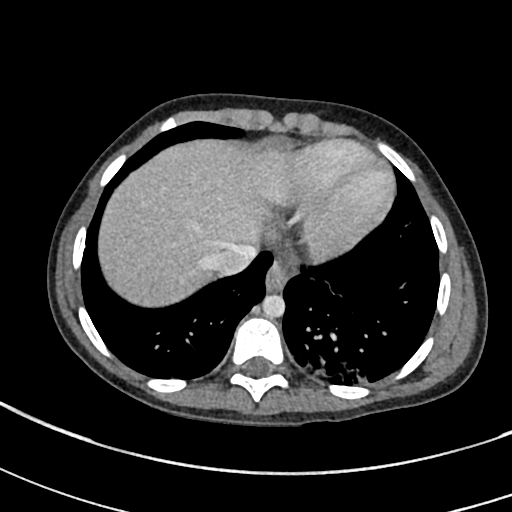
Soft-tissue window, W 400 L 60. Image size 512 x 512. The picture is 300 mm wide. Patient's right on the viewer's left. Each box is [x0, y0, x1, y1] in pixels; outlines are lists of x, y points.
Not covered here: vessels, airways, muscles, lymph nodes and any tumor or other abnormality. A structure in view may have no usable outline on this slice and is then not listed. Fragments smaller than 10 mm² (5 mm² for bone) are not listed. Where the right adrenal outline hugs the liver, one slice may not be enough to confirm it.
CT, axial slice, 10 y, girl, with contrast.
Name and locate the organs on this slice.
| Label | Position |
|---|---|
| Right lung | outline 191,122 226,126 237,129 240,134 176,141 129,171 111,190 103,206 95,238 97,265 105,285 131,306 162,310 187,300 223,278 243,272 262,252 269,253 272,259 263,278 263,296 237,322 223,356 214,367 196,377 183,378 173,372 168,377 153,377 127,365 102,338 84,302 82,259 87,247 88,229 109,182 130,158 159,134 with a hole 189,329 194,333 190,342 195,351 183,340 |
| Liver | outline 197,139 237,139 262,153 248,171 253,190 270,209 261,248 241,271 207,283 179,301 156,308 137,305 108,285 100,267 97,241 106,204 117,186 135,169 170,146 |
| Vertebral canal | outline 254,356 261,356 269,361 271,365 271,373 268,376 263,378 253,378 247,374 245,370 245,364 250,358 |
| Heart | outline 333,137 357,138 378,150 393,169 395,199 379,223 350,248 323,261 298,263 268,243 266,233 274,209 257,192 250,173 253,166 271,152 |
| Esophagus | outline 275,260 286,266 291,272 291,275 283,285 282,292 280,294 268,294 266,292 266,275 |
| Left lung | outline 397,171 413,187 437,247 439,282 435,308 419,346 404,363 373,381 355,361 345,359 343,354 335,356 341,368 333,373 326,370 326,363 331,359 325,359 320,353 316,363 306,358 305,363 300,364 296,357 302,352 293,353 284,336 286,285 303,269 319,268 345,256 384,223 398,195 with a hole 324,278 344,296 333,296 322,281 with a hole 335,326 338,327 338,341 335,343 327,335 with a hole 317,327 324,334 321,340 311,338 |
| Bone | outline 81,228 84,228 85,230 84,247 81,255 81,260 76,268 73,264 73,247 76,236; outline 80,308 83,308 89,317 108,355 102,353 94,345 85,332 79,318; outline 122,155 125,157 122,164 110,179 105,184 102,185 100,182 103,173 113,161; outline 171,379 182,380 185,383 185,385 181,389 171,392 160,392 148,385 148,383 151,380; [161, 118, 176, 130]; outline 235,374 240,374 256,380 279,374 287,382 287,384 286,386 273,385 268,388 256,401 251,393 245,387 237,383 232,383 231,378; outline 253,318 266,320 277,330 282,354 282,360 279,363 275,364 262,355 254,355 240,364 234,362 237,332 245,322; outline 332,385 360,387 366,389 368,392 367,394 359,398 343,398 331,392 330,386; outline 380,144 394,151 405,162 413,174 414,178 412,180 406,176 380,150; outline 430,338 433,342 427,355 410,372 402,377 397,377 405,364 425,341; outline 433,216 442,225 445,234 447,247 444,252 439,248 434,236 431,224 431,219; outline 444,274 447,274 449,277 450,293 445,311 441,314 437,306 437,301 440,282 |
| Body surface (skin) | outline 216,92 320,100 354,106 389,121 423,151 467,224 479,254 487,292 488,317 483,350 474,370 458,388 423,405 337,423 293,427 233,425 179,417 148,407 101,378 70,348 54,321 46,282 50,244 68,199 97,158 148,111 175,98 |